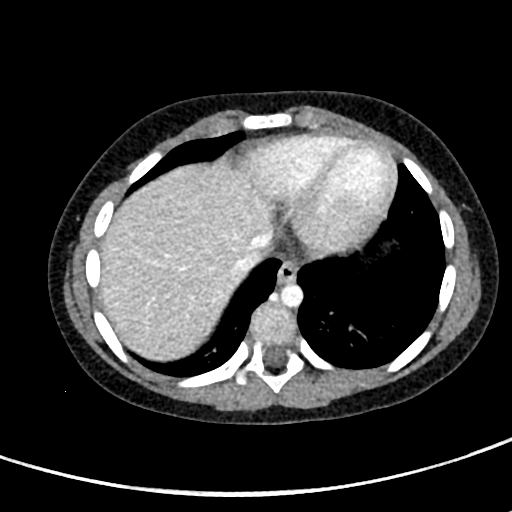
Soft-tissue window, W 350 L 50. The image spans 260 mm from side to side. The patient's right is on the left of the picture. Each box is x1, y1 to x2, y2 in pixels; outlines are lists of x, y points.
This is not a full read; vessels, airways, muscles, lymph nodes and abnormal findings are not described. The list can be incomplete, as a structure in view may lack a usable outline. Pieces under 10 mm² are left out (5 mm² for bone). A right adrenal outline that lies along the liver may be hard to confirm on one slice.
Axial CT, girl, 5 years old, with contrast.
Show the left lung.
Outline [401, 166, 425, 193, 437, 215, 443, 243, 443, 274, 437, 302, 421, 332, 395, 356, 367, 367, 340, 365, 323, 357, 300, 328, 298, 313, 306, 293, 298, 282, 298, 273, 315, 264, 337, 264, 354, 291, 377, 296, 394, 292, 415, 276, 416, 249, 412, 238, 386, 227, 400, 183] with a hole [350, 314, 373, 326, 357, 325, 368, 335, 371, 346, 368, 349, 356, 334, 353, 340, 356, 349, 347, 346, 343, 354, 341, 345, 347, 340, 345, 319] with a hole [394, 316, 398, 327, 396, 331, 387, 323, 387, 318] with a hole [319, 317, 338, 325, 328, 334, 319, 332]; x1=378 y1=258 x2=399 y2=281.
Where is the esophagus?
At x1=279 y1=261 x2=295 y2=281.
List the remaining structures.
Spinal canal: x1=263 y1=344 x2=287 y2=368
Right lung: outline [234, 133, 241, 134, 241, 138, 219, 155, 211, 159, 181, 163, 144, 182, 141, 182, 141, 180, 161, 160, 178, 146, 194, 140, 219, 138]; outline [269, 260, 275, 260, 279, 263, 275, 272, 275, 282, 272, 290, 250, 312, 243, 337, 233, 352, 219, 365, 206, 368, 202, 361, 211, 354, 216, 353, 218, 347, 214, 344, 208, 350, 201, 352, 214, 339, 240, 288, 262, 264]
Heart: outline [310, 130, 338, 132, 378, 142, 391, 156, 396, 169, 397, 185, 385, 215, 361, 242, 346, 251, 324, 254, 303, 248, 287, 226, 285, 206, 254, 186, 240, 160, 240, 149, 246, 140]
Liver: outline [230, 152, 237, 154, 239, 166, 249, 184, 275, 206, 273, 249, 239, 280, 212, 329, 194, 349, 169, 360, 139, 355, 119, 338, 102, 302, 102, 245, 108, 226, 119, 207, 146, 186, 174, 170, 210, 164]
Stomach: outline [390, 231, 401, 234, 409, 244, 413, 257, 409, 273, 399, 285, 392, 289, 371, 290, 358, 286, 354, 282, 352, 275, 354, 261, 374, 239]
Skeleton: x1=86 y1=252 x2=99 y2=284; x1=94 y1=203 x2=112 y2=234; outline [97, 314, 103, 316, 111, 327, 121, 347, 123, 353, 122, 357, 118, 356, 112, 350, 102, 336, 95, 321, 95, 316]; x1=131 y1=154 x2=158 y2=180; outline [242, 345, 244, 345, 247, 348, 248, 355, 229, 377, 212, 383, 193, 387, 189, 387, 184, 384, 186, 380, 214, 370, 224, 364]; x1=245 y1=114 x2=288 y2=127; x1=248 y1=346 x2=263 y2=374; outline [292, 356, 297, 356, 301, 360, 300, 369, 292, 375, 279, 389, 273, 389, 265, 381, 264, 377, 279, 376, 283, 374, 286, 371, 289, 360]; x1=301 y1=343 x2=326 y2=367; outline [424, 334, 426, 334, 428, 337, 425, 344, 419, 352, 404, 365, 398, 369, 393, 370, 391, 368, 392, 363, 413, 342]; x1=406 y1=161 x2=430 y2=189; x1=440 y1=214 x2=453 y2=245; x1=440 y1=268 x2=455 y2=306
Outer skin contour: outline [283, 90, 351, 92, 384, 100, 420, 120, 446, 145, 477, 194, 497, 249, 498, 289, 483, 335, 456, 369, 422, 393, 389, 407, 337, 419, 276, 425, 210, 423, 158, 413, 116, 397, 97, 384, 77, 362, 52, 311, 48, 292, 48, 257, 66, 204, 102, 153, 131, 125, 155, 110, 199, 96]